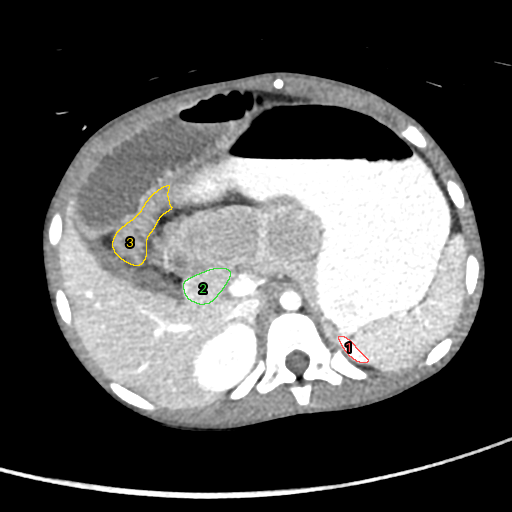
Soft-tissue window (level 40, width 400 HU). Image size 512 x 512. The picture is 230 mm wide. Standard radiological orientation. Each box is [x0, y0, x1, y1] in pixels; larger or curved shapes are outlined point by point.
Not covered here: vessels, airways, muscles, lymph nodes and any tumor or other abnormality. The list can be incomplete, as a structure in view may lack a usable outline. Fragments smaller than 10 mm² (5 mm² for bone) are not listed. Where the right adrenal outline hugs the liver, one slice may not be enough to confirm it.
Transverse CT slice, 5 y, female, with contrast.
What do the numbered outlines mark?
1: left kidney
2: duodenum
3: large intestine
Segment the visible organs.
Liver: outline 68,204 69,225 77,243 90,262 113,281 132,290 179,303 207,305 235,301 228,322 199,346 191,365 194,383 207,392 222,393 221,397 191,407 165,407 117,382 97,364 72,321 60,265 59,248
Gallbladder: outline 72,220 118,260 130,267 148,270 162,276 177,288 178,294 164,296 141,291 121,283 104,273 93,262 80,243 72,228
Small intestine: outline 238,87 258,90 266,95 267,101 216,152 157,187 134,214 108,234 96,237 74,218 71,209 74,190 94,160 108,146 152,118 213,92; outline 284,198 291,198 319,226 318,246 309,259 264,259 224,266 192,263 168,251 160,264 150,260 157,235 178,218 213,208 256,206
Large intestine: outline 166,185 169,185 167,195 172,207 159,218 147,237 145,259 139,265 133,265 124,261 114,252 112,247 112,241 116,232 141,210 145,202 154,192
Stomach: outline 302,101 342,104 383,120 428,167 450,210 449,235 437,259 433,279 420,301 404,311 368,321 349,334 342,333 321,311 315,287 315,262 323,227 321,221 294,197 258,201 228,190 218,199 188,207 176,207 170,200 171,187 216,156 255,112 269,105
Duodenum: outline 213,268 226,268 230,271 229,279 222,290 209,303 199,304 188,299 183,289 184,281 196,274
Right kidney: outline 234,324 245,324 254,333 256,354 251,368 243,379 227,389 206,389 200,386 194,377 196,355 210,338
Right adrenal gland: [236, 316, 255, 325]
Pancreas: outline 260,262 309,264 313,269 313,287 316,300 315,307 311,306 308,302 299,283 292,276 281,272 257,273 253,271 251,265
Spinal canal: [286, 351, 308, 372]
Left adrenal gland: [322, 320, 337, 341]
Left kidney: [338, 336, 368, 362]
Spleen: outline 456,234 464,241 465,261 462,304 453,326 414,364 393,370 377,369 354,341 355,334 367,324 398,318 418,306 437,276 438,264 449,240
Bones: [49, 214, 61, 244]; [56, 290, 70, 323]; [110, 383, 153, 409]; outline 286,313 308,317 329,351 330,358 339,350 366,376 354,379 337,371 341,377 339,384 318,378 308,380 303,375 310,357 296,348 285,356 284,361 285,366 295,376 292,382 280,383 273,389 261,393 256,387 265,375 264,370 244,396 233,399 231,395 234,390 259,362 266,363 269,327 274,319; [291, 385, 311, 405]; [402, 126, 426, 147]; [426, 339, 451, 364]; [447, 181, 464, 208]; [465, 256, 478, 293]
Skin surface: outline 274,72 318,76 366,90 410,116 433,138 462,180 475,215 484,266 479,306 465,339 451,359 426,380 392,397 356,409 286,417 232,430 190,430 162,425 136,413 110,395 85,369 66,341 52,309 45,276 43,228 46,212 78,150 96,130 117,116 170,93 229,84